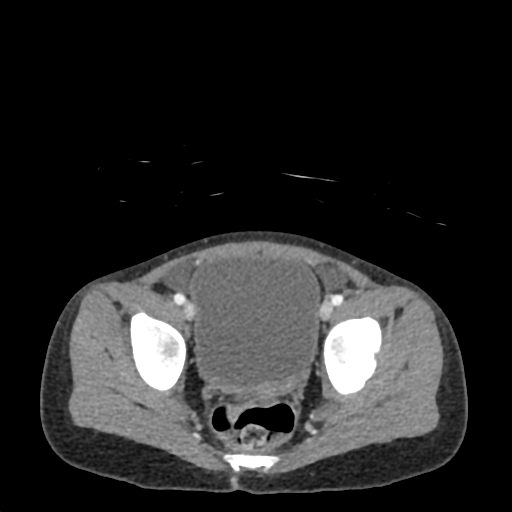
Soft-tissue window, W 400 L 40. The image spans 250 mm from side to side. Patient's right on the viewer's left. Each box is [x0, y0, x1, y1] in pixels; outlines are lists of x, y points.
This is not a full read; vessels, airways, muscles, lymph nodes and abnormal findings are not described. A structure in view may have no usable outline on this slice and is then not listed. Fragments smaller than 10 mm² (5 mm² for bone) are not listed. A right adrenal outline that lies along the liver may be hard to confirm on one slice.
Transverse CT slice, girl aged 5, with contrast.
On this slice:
[{"structure": "bladder", "location": ["outline 238,254 288,256 309,267 317,280 315,351 308,368 294,379 229,389 211,384 200,372 191,281 202,264"]},
{"structure": "rectum", "location": ["outline 225,401 240,404 285,401 295,411 296,425 293,433 284,443 268,452 252,453 233,449 219,438 210,424 210,414 213,408"]},
{"structure": "uterus with cervix", "location": ["[253, 383, 288, 397]"]},
{"structure": "bone", "location": ["outline 141,312 171,326 183,339 185,346 183,366 175,383 166,390 159,390 148,384 136,367 130,329 132,318", "[225, 454, 276, 470]", "outline 365,317 375,320 380,330 379,349 373,355 376,364 372,374 360,389 343,394 334,387 328,376 324,361 325,341 331,330 339,323"]},
{"structure": "body surface (skin)", "location": ["outline 253,230 300,234 340,248 413,283 439,306 455,334 467,389 466,428 450,459 429,472 379,487 327,493 254,495 143,488 84,471 54,451 42,427 40,384 52,331 73,295 101,276 189,242 221,233"]}]